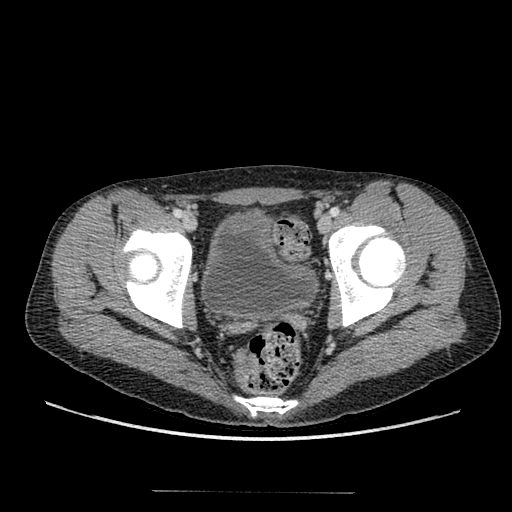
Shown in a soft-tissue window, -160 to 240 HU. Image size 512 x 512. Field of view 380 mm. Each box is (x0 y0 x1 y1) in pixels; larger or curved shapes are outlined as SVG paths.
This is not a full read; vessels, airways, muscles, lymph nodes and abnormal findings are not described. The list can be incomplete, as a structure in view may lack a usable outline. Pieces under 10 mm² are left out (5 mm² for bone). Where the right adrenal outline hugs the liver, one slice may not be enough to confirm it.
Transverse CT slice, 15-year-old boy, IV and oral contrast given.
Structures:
Head of the right femur: (129 253 156 279)
Bladder: outline M248 211H261L269 216L271 247L284 263L306 267L315 273L317 293L313 305L276 315L249 317L218 313L204 304L202 278L212 233L228 216Z
Rectum: outline M277 320H287L299 330L303 344L302 367L289 387L278 395L243 394L234 382L232 356L254 332Z
Large bowel: (272 213 312 260)
Head of the left femur: (360 237 405 283)
Remaining bones: outline M139 229L151 233L177 232L189 242L191 260L182 297L181 327L173 326L137 308L127 290L128 281L142 284L154 282L162 271L161 261L153 252L144 248L124 251L133 232Z; outline M235 397L244 399L256 397H271L278 398L284 402L294 400L297 403L293 407H291L281 414L277 411L257 410L255 415H252L248 408L239 401H237Z; outline M349 225H374L383 229L380 234L366 238L356 248L350 258V266L357 277L366 285L380 288L384 284L387 288L392 289V293L388 302L381 309L345 326L342 323L339 286L330 259L329 240L335 232Z
Body surface (skin): outline M265 165L392 174L424 182L448 196L467 219L497 294L500 323L492 345L452 375L396 401L308 431L279 433L213 425L165 411L71 368L34 343L26 327L28 297L48 235L57 219L73 203L101 188L126 180Z